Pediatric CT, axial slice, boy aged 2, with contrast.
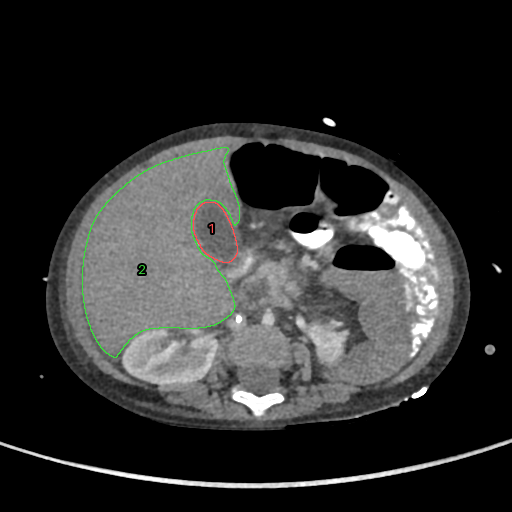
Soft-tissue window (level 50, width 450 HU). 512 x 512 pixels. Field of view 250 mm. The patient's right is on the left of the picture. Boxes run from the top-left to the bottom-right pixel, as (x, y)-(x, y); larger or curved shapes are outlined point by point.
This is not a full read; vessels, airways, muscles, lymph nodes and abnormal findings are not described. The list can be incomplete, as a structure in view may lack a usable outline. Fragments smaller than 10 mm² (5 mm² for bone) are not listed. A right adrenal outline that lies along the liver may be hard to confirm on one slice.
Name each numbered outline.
1: gallbladder
2: liver
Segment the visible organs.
Liver: outline (220, 147) (228, 148) (223, 162) (239, 205) (239, 220) (234, 225) (219, 202) (206, 199) (193, 210) (191, 231) (200, 251) (215, 263) (225, 278) (235, 305) (233, 311) (220, 322) (206, 327) (143, 330) (131, 338) (116, 357) (109, 355) (100, 347) (90, 329) (82, 294) (84, 251) (96, 215) (120, 188) (148, 168); 51.6 cm². Right kidney at outline (149, 330) (165, 330) (184, 348) (190, 342) (202, 337) (215, 340) (217, 348) (210, 367) (199, 379) (183, 383) (158, 384) (132, 376) (125, 369) (122, 356) (139, 334); 9.3 cm². Gallbladder: outline (204, 202) (217, 203) (223, 209) (231, 224) (236, 240) (237, 253) (229, 262) (219, 261) (206, 254) (196, 239) (193, 230) (194, 214) (196, 209); 4.8 cm². Large intestine at outline (245, 248) (252, 248) (255, 250) (260, 257) (260, 261) (256, 266) (248, 271) (240, 279) (232, 279) (226, 275) (224, 270) (235, 261) (242, 250); outline (246, 142) (276, 143) (360, 164) (385, 179) (389, 190) (376, 209) (344, 218) (334, 217) (323, 198) (310, 207) (281, 211) (247, 207) (232, 183) (226, 163) (228, 156); outline (354, 242) (378, 246) (395, 260) (404, 283) (410, 343) (406, 360) (394, 374) (368, 384) (331, 382) (321, 374) (323, 369) (338, 366) (351, 348) (368, 338) (358, 320) (360, 304) (339, 291) (327, 290) (318, 282) (336, 248); 42.6 cm². The duodenum is at outline (268, 261) (282, 261) (288, 266) (287, 276) (282, 285) (282, 292) (292, 301) (293, 307) (291, 309) (268, 306) (262, 309) (248, 310) (240, 301) (239, 286) (241, 281); 4.8 cm². Pancreas at (284, 280)-(302, 298). Small intestine: outline (391, 191) (405, 202) (429, 238) (440, 280) (440, 303) (435, 324) (425, 343) (407, 364) (411, 337) (406, 284) (396, 259) (364, 233) (338, 232) (325, 246) (309, 250) (296, 242) (286, 227) (293, 213) (311, 209) (321, 200) (336, 220) (369, 214) (382, 205); 19.0 cm². The left kidney is at outline (312, 322) (323, 322) (335, 329) (341, 335) (343, 339) (344, 349) (341, 360) (337, 364) (333, 366) (326, 366) (319, 361) (316, 347) (308, 334) (308, 327); 2.8 cm². Bones at outline (234, 390) (245, 391) (259, 398) (267, 394) (278, 393) (283, 397) (283, 399) (280, 402) (274, 403) (264, 409) (261, 414) (256, 415) (250, 407) (233, 398) (232, 396). Skin surface at outline (220, 122) (271, 124) (340, 136) (394, 162) (437, 205) (451, 225) (467, 264) (469, 311) (461, 340) (436, 379) (366, 415) (351, 419) (284, 429) (238, 431) (231, 428) (180, 427) (135, 415) (97, 393) (73, 372) (52, 338) (46, 316) (48, 265) (66, 219) (83, 195) (105, 173) (137, 150) (180, 130).